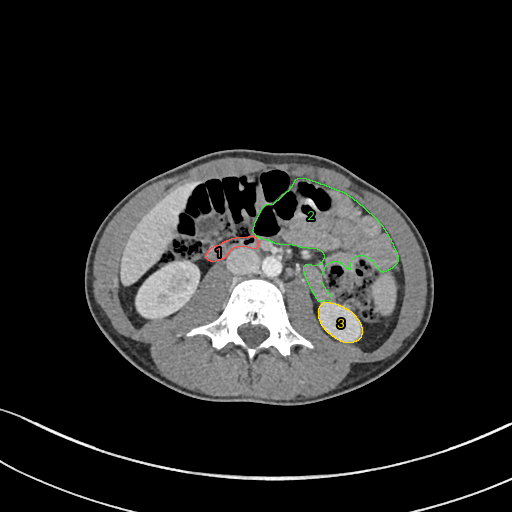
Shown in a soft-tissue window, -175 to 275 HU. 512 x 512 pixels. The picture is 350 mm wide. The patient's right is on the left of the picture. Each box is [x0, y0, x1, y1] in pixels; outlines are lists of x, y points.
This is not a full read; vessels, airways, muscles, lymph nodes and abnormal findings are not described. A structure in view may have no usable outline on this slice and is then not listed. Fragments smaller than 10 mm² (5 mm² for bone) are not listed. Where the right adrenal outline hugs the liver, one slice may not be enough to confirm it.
Axial CT image, 16 y, boy, with contrast.
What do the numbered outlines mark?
1: duodenum
2: small intestine
3: left kidney
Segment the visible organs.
- Liver: outline 193,181 197,183 187,195 184,205 177,215 170,240 150,267 130,284 124,285 120,278 120,266 122,253 130,234 151,208 179,186; about 15.0 cm² on this slice
- Right kidney: outline 179,261 191,262 199,269 199,282 192,296 182,307 169,315 157,319 149,319 142,316 135,306 135,297 140,286 160,268; about 12.5 cm² on this slice
- Large intestine: outline 272,168 288,172 291,183 273,202 261,206 250,234 219,241 196,261 174,260 157,265 176,232 179,215 196,185 208,178 254,174 with a hole 209,213 217,215 221,225 214,233 204,235 198,231 196,220; outline 359,257 367,259 379,273 371,282 370,289 375,309 382,319 373,323 365,323 352,309 337,301 324,284 324,273 330,264 341,264 349,272 352,269 352,262; about 39.4 cm² on this slice
- Gallbladder: [197, 214, 219, 234]; about 1.7 cm² on this slice
- Duodenum: outline 252,235 256,237 258,240 258,246 256,248 237,246 234,247 224,258 215,261 210,261 205,257 208,250 213,246 218,245 231,238 247,237; about 3.2 cm² on this slice
- Small intestine: outline 297,178 342,191 362,205 387,232 398,255 397,263 382,272 363,255 351,260 350,269 337,261 330,262 322,272 321,281 331,300 318,301 306,280 303,266 319,264 323,253 316,248 274,243 252,231 261,208 277,200; about 40.0 cm² on this slice
- Left kidney: [318, 302, 362, 342]; about 6.1 cm² on this slice
- Spleen: [372, 273, 396, 315]; about 3.7 cm² on this slice
- Skeleton: outline 252,279 268,282 279,290 289,324 312,347 295,343 290,346 289,354 285,355 273,345 260,347 269,337 270,331 263,324 254,324 250,321 242,323 236,330 244,345 229,341 217,348 213,346 212,339 208,335 200,333 187,335 193,329 215,321 224,311 233,289 238,284; [248, 349, 255, 357]
- Outer skin contour: outline 237,149 309,154 335,162 390,198 417,229 431,263 431,312 422,334 410,351 376,379 345,393 299,405 199,399 167,387 142,372 117,350 96,323 86,298 84,274 90,246 107,215 130,192 155,176 213,152